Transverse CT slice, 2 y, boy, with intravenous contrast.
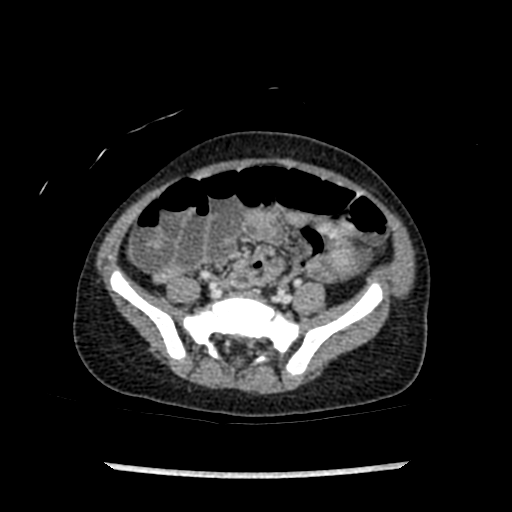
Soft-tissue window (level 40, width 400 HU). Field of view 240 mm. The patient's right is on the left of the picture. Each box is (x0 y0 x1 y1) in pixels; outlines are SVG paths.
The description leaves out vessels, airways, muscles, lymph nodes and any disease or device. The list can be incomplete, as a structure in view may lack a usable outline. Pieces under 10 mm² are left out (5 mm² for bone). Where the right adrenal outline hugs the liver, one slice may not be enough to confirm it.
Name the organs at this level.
Spleen, small intestine and large intestine.
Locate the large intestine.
At (292 221 335 282); (356 245 371 275); about 5.0 cm² on this slice.
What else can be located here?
Spleen: (329 232 356 276); about 2.1 cm² on this slice
Small intestine: outline M263 162L285 163L364 194L386 217L390 228L388 238L374 244L349 235L333 221L324 219L284 222L279 250L288 267L272 282L254 288L228 289L219 282L217 271L206 265L164 283H156L131 261L128 246L132 226L146 204L163 189L185 177Z; about 44.7 cm² on this slice
Skeleton: outline M116 271L143 300L170 317L184 350V355L181 358L177 359L169 354L164 342V338L155 322L145 312L112 288L110 280Z; outline M234 297L255 300L271 308L274 314L270 320L273 321L279 315L287 322L296 325L298 327L296 337L281 352L268 336L251 337L239 333L213 331L209 334L207 341L211 345V350L216 354L214 357L205 343H198L194 339L184 326V319L188 316L198 317L203 312L210 311L216 302Z; (257 356 264 361); outline M372 284H377L381 289L382 298L377 304L361 318L332 333L319 345L309 359L304 370L301 373L292 374L286 366L301 347L306 334L317 327L324 326L336 320L349 311L361 299Z
Outer skin contour: outline M239 131L299 134L336 146L370 167L409 213L427 253L430 295L423 361L413 381L401 392L374 403L332 411L279 417H237L193 411L125 395L100 382L85 366L74 341L73 314L80 273L98 232L131 194L177 156L205 140Z